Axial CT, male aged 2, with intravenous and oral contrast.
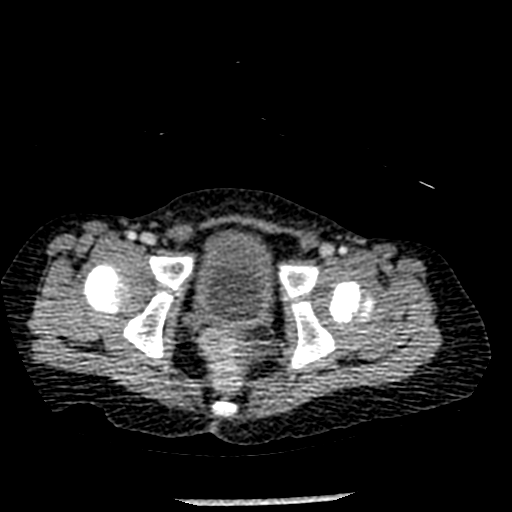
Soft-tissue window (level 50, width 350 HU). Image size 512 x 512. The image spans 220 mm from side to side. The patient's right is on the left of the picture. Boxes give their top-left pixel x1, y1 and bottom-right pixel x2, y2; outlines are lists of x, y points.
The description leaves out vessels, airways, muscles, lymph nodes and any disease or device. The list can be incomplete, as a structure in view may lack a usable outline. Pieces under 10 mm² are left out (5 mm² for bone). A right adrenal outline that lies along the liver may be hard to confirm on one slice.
Anatomy:
[{"structure": "urinary bladder", "location": ["outline [227, 229, 252, 232, 261, 237, 271, 250, 275, 272, 274, 303, 271, 319, 264, 327, 243, 329, 220, 325, 204, 318, 196, 306, 195, 287, 206, 239]"]},
{"structure": "rectum", "location": ["outline [210, 325, 253, 334, 265, 345, 262, 359, 249, 369, 242, 387, 233, 395, 220, 392, 210, 383, 202, 356, 195, 342, 196, 331]"]},
{"structure": "right proximal femur", "location": ["x1=85 y1=264 x2=122 y2=317"]},
{"structure": "left proximal femur", "location": ["x1=329 y1=281 x2=377 y2=323"]},
{"structure": "other bones", "location": ["outline [161, 292, 165, 292, 170, 295, 172, 300, 169, 303, 169, 307, 161, 327, 162, 355, 160, 357, 151, 357, 124, 336, 124, 329, 132, 319, 141, 315, 152, 299]", "x1=149 y1=256 x2=192 y2=289", "x1=213 y1=402 x2=235 y2=414", "x1=280 y1=266 x2=317 y2=297", "outline [300, 302, 309, 303, 317, 322, 334, 341, 334, 348, 318, 359, 310, 361, 301, 367, 295, 368, 292, 366, 292, 358, 298, 345, 299, 337, 297, 321, 292, 305]"]},
{"structure": "outer skin contour", "location": ["outline [209, 188, 247, 188, 269, 192, 361, 234, 408, 240, 437, 252, 459, 279, 487, 333, 487, 360, 472, 389, 459, 400, 428, 411, 312, 437, 254, 446, 233, 445, 204, 436, 164, 438, 137, 433, 119, 427, 91, 407, 58, 407, 50, 403, 36, 386, 23, 361, 1, 303, 4, 299, 1, 274, 16, 253, 37, 229, 57, 217, 73, 213, 141, 214, 183, 194]"]}]